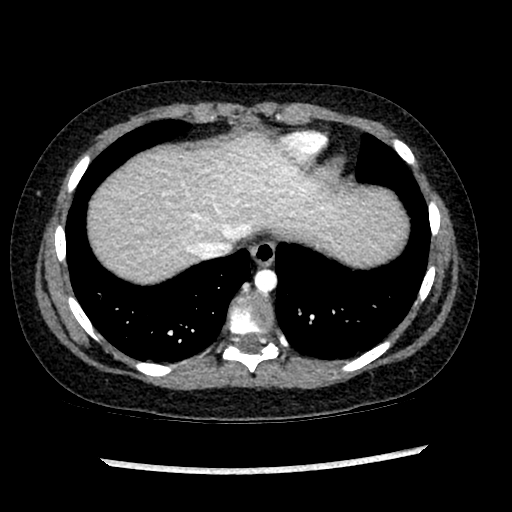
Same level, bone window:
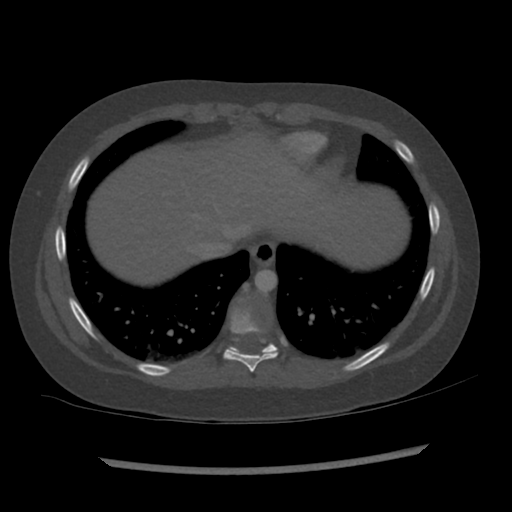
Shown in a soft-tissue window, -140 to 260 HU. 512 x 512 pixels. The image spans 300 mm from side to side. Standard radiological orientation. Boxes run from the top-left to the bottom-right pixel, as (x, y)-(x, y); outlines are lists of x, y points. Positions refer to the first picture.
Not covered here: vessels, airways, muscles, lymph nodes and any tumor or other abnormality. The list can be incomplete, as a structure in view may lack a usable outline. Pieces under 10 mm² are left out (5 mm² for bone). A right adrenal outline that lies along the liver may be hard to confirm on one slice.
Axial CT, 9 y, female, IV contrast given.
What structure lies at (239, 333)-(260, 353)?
Vertebral canal.
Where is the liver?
Outline (249, 131) (260, 132) (269, 138) (273, 150) (318, 188) (328, 190) (344, 184) (362, 183) (389, 190) (408, 218) (408, 235) (402, 250) (375, 267) (361, 269) (342, 263) (309, 245) (282, 241) (267, 229) (259, 229) (235, 245) (225, 241) (191, 244) (186, 250) (200, 258) (199, 261) (146, 285) (120, 277) (99, 261) (88, 237) (88, 207) (96, 190) (123, 163) (156, 146) (169, 144) (183, 150) (197, 150); area 102.2 cm².
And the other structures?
Right lung: outline (164, 120) (179, 121) (185, 127) (132, 153) (89, 194) (83, 219) (89, 251) (114, 278) (140, 288) (161, 286) (203, 262) (226, 258) (242, 250) (249, 254) (249, 276) (231, 296) (219, 332) (209, 344) (177, 358) (170, 355) (156, 359) (150, 352) (144, 359) (137, 359) (111, 343) (78, 300) (68, 266) (66, 223) (78, 185) (90, 165) (125, 134); area 52.2 cm²
Left lung: outline (365, 134) (376, 138) (397, 155) (423, 197) (429, 224) (427, 262) (407, 312) (376, 343) (366, 349) (358, 348) (346, 357) (309, 355) (288, 340) (278, 322) (277, 248) (282, 244) (298, 246) (350, 272) (363, 273) (393, 264) (410, 243) (412, 216) (398, 192) (389, 185) (361, 181) (357, 177) (358, 157) with a hole (311, 313) (316, 317) (310, 326) (307, 316); area 51.5 cm²
Heart: outline (299, 127) (328, 129) (338, 133) (345, 140) (347, 146) (346, 168) (341, 178) (331, 187) (323, 188) (315, 184) (290, 165) (274, 148) (274, 143) (280, 134); area 11.2 cm²
Esophagus: (252, 241)-(274, 266); area 1.6 cm²
Bone: (54, 226)-(65, 260); outline (86, 156) (89, 159) (87, 166) (76, 185) (71, 190) (69, 190) (69, 178) (74, 168); outline (69, 298) (75, 300) (89, 320) (92, 331) (97, 338) (96, 339) (91, 336) (81, 326) (74, 316) (69, 306); (137, 363)-(170, 376); outline (270, 343) (272, 343) (277, 348) (277, 355) (274, 358) (263, 359) (256, 365) (253, 371) (250, 371) (240, 361) (225, 359) (223, 356) (224, 351) (230, 346) (237, 348) (241, 353) (261, 355) (262, 349); (230, 308)-(260, 333); (280, 337)-(286, 345); outline (386, 342) (389, 343) (388, 347) (369, 363) (354, 370) (345, 370) (343, 368) (350, 362); (394, 140)-(413, 163); (420, 267)-(434, 299); (429, 203)-(440, 234)
Body surface (skin): outline (171, 80) (306, 82) (349, 86) (395, 103) (428, 131) (451, 162) (465, 189) (479, 247) (477, 292) (469, 321) (456, 349) (433, 378) (402, 397) (340, 415) (277, 423) (225, 423) (179, 421) (90, 403) (68, 391) (45, 369) (22, 331) (10, 274) (12, 226) (26, 182) (50, 142) (86, 108) (128, 88)